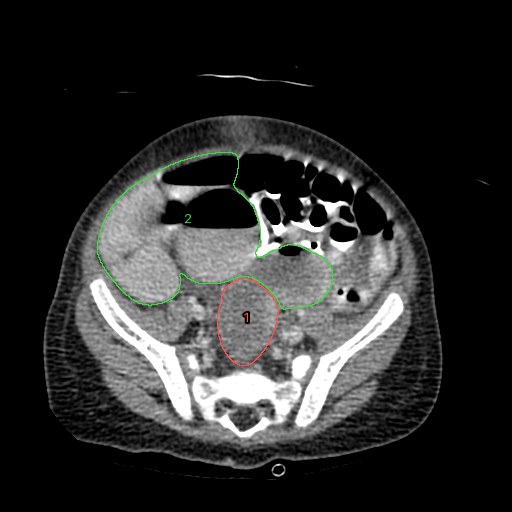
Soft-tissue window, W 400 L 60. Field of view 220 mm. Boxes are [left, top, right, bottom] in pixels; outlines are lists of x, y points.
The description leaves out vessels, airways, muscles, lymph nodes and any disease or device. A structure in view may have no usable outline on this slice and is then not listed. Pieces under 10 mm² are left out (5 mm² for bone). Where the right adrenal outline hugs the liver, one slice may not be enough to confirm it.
Pediatric CT, axial slice, boy, 2 years old, with intravenous and oral contrast.
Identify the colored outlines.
1: rectum
2: large intestine
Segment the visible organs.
- Large intestine: outline 215,152 237,155 238,168 233,184 253,206 257,216 260,240 255,253 258,257 281,246 294,244 320,255 330,265 333,274 330,288 317,303 283,309 275,296 251,277 198,283 181,273 178,292 172,298 148,305 131,299 108,275 97,254 97,241 106,214 116,200 132,185 170,164
- Rectum: outline 241,278 253,280 266,289 275,300 278,309 277,322 268,344 248,365 239,365 227,356 220,343 217,328 222,291 228,284
- Small intestine: outline 245,151 276,152 331,170 366,188 386,209 397,231 399,265 362,312 343,313 330,306 327,297 335,274 332,264 322,254 305,245 287,242 258,255 261,244 258,213 252,201 236,186 240,156
- Bones: outline 100,278 116,303 132,321 154,339 175,349 174,353 187,384 190,398 191,415 188,419 174,407 164,383 151,362 135,346 118,334 101,313 90,287 94,280; [190, 358, 196, 367]; outline 301,355 309,357 309,367 300,379 295,380 299,384 300,392 295,401 289,402 291,406 282,421 276,422 275,405 268,398 261,398 253,403 238,403 228,397 220,397 214,401 213,416 220,418 227,414 240,432 252,428 263,417 271,422 250,436 241,437 217,420 206,418 194,397 192,385 196,376 215,381 244,372 259,374 276,384 290,382 294,378 292,362; outline 391,293 397,294 402,302 403,308 399,315 380,334 345,361 335,376 316,417 305,426 299,426 296,423 296,418 305,390 320,358 338,348 360,331 378,312
- Skin surface: outline 232,114 287,120 336,140 386,182 417,223 431,261 441,337 442,373 431,411 405,437 342,457 235,470 91,443 74,434 54,411 44,378 44,325 62,257 79,216 101,186 155,138 194,120